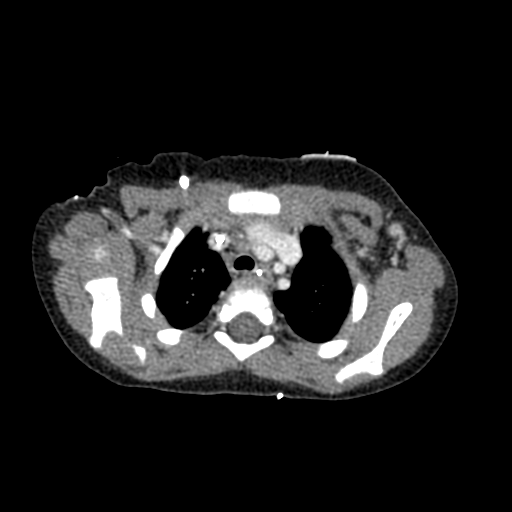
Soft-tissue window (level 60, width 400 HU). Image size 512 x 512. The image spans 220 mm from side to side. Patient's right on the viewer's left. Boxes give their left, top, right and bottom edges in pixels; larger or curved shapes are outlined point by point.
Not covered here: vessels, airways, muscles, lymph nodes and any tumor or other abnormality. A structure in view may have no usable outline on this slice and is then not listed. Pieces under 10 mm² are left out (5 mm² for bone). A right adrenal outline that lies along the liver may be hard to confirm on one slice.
Axial CT, 2-year-old male, contrast-enhanced.
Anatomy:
The vertebral canal is at left=229, top=312, right=260, bottom=342. Right lung at outline (195, 230) (199, 232) (199, 239) (204, 247) (214, 252) (223, 263) (228, 281) (215, 294) (207, 312) (200, 319) (190, 325) (177, 327) (160, 308) (158, 292) (162, 276) (174, 253); area 7.7 cm². The left lung is at outline (313, 228) (325, 234) (327, 246) (342, 264) (349, 282) (347, 310) (335, 332) (322, 341) (313, 341) (297, 332) (274, 300) (276, 293) (286, 292) (292, 286) (294, 272) (304, 257) (302, 235); area 9.6 cm². The esophagus is at left=252, top=262, right=272, bottom=284. Bone: left=85, top=277, right=122, bottom=347; left=133, top=345, right=145, bottom=361; left=141, top=293, right=155, bottom=317; outline (176, 227) (183, 232) (183, 237) (174, 247) (164, 267) (157, 274) (154, 271) (155, 264) (160, 254) (166, 248) (168, 241); left=157, top=328, right=181, bottom=344; outline (218, 331) (225, 333) (233, 342) (238, 344) (253, 344) (262, 337) (267, 335) (272, 336) (273, 341) (266, 347) (240, 360) (226, 346) (216, 339) (214, 334); left=219, top=289, right=272, bottom=325; left=228, top=191, right=280, bottom=214; left=318, top=339, right=347, bottom=358; outline (403, 302) (410, 303) (412, 309) (394, 334) (387, 341) (383, 349) (381, 362) (382, 371) (378, 374) (372, 374) (366, 371) (355, 373) (340, 382) (338, 381) (336, 379) (336, 374) (342, 368) (369, 353) (378, 344) (390, 312) (398, 304); left=352, top=283, right=367, bottom=321. Body surface (skin): outline (176, 151) (188, 152) (205, 160) (220, 155) (251, 154) (298, 158) (303, 162) (359, 161) (384, 178) (428, 230) (455, 278) (455, 314) (432, 358) (414, 375) (395, 386) (343, 400) (186, 394) (132, 387) (113, 382) (80, 361) (59, 336) (38, 292) (31, 251) (36, 223) (53, 204) (76, 195) (87, 196) (94, 187) (100, 187) (105, 176) (116, 167) (132, 162) (148, 165) (154, 157).